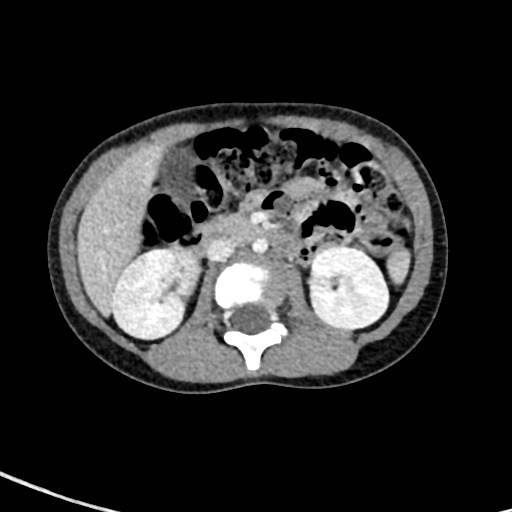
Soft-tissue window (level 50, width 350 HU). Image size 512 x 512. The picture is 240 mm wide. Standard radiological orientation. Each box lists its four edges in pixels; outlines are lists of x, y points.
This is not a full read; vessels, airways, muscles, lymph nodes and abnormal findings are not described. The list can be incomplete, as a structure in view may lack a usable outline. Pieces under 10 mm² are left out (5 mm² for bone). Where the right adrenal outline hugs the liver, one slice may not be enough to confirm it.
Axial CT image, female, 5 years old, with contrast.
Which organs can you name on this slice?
Spinal canal, liver, gallbladder, spleen, pancreas, duodenum, small intestine, large intestine, right kidney and left kidney.
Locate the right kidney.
Outline (158, 248) (183, 249) (193, 253) (199, 260) (200, 272) (177, 327) (161, 337) (139, 338) (126, 332) (117, 323) (112, 310) (112, 296) (118, 280) (130, 263) (141, 254).
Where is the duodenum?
Outline (218, 215) (221, 216) (220, 228) (223, 235) (214, 238) (208, 243) (203, 257) (200, 257) (192, 249) (186, 247) (173, 246) (175, 243) (193, 232) (203, 223); left=265, top=229, right=296, bottom=255.
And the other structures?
Spinal canal: left=230, top=303, right=271, bottom=334
Liver: outline (163, 138) (167, 139) (167, 144) (157, 163) (139, 217) (136, 247) (113, 285) (109, 296) (110, 314) (106, 317) (90, 298) (80, 272) (77, 256) (80, 222) (86, 206) (104, 181) (132, 155)
Gallbladder: left=158, top=147, right=194, bottom=201
Spleen: left=387, top=246, right=409, bottom=284
Pancreas: left=222, top=214, right=262, bottom=244
Small intestine: outline (299, 176) (310, 176) (328, 189) (348, 194) (381, 214) (383, 219) (366, 225) (350, 244) (337, 243) (323, 248) (304, 267) (294, 259) (299, 249) (298, 242) (282, 221) (274, 221) (269, 213) (261, 210) (251, 211) (246, 218) (240, 215) (241, 202) (249, 192) (279, 188)
Large intestine: outline (254, 123) (266, 128) (302, 127) (364, 144) (401, 190) (403, 208) (411, 222) (407, 240) (394, 246) (382, 258) (372, 256) (360, 236) (369, 226) (381, 224) (386, 216) (343, 189) (329, 187) (312, 175) (299, 174) (274, 187) (248, 190) (241, 197) (237, 212) (216, 213) (170, 245) (141, 249) (139, 230) (154, 180) (179, 202) (186, 203) (194, 195) (196, 159) (190, 148) (194, 135) (221, 125) (244, 128)
Left kidney: outline (334, 246) (348, 246) (362, 251) (375, 263) (383, 277) (388, 293) (387, 307) (378, 318) (365, 326) (335, 327) (324, 322) (312, 305) (312, 261) (319, 253)
Skeleton: left=215, top=263, right=266, bottom=307; outline (274, 323) (281, 324) (286, 332) (285, 334) (280, 335) (280, 341) (278, 343) (269, 345) (263, 349) (259, 357) (259, 366) (253, 370) (248, 368) (241, 350) (237, 346) (229, 344) (224, 339) (224, 335) (228, 331) (237, 331) (246, 335) (255, 335) (270, 329) (272, 324)
Outer skin contour: outline (230, 101) (311, 102) (361, 112) (398, 133) (427, 170) (445, 219) (448, 256) (445, 286) (435, 317) (423, 337) (389, 367) (359, 381) (334, 387) (254, 385) (213, 393) (179, 393) (147, 385) (112, 368) (80, 341) (64, 318) (50, 281) (47, 235) (56, 201) (78, 164) (103, 140) (141, 120) (187, 106)